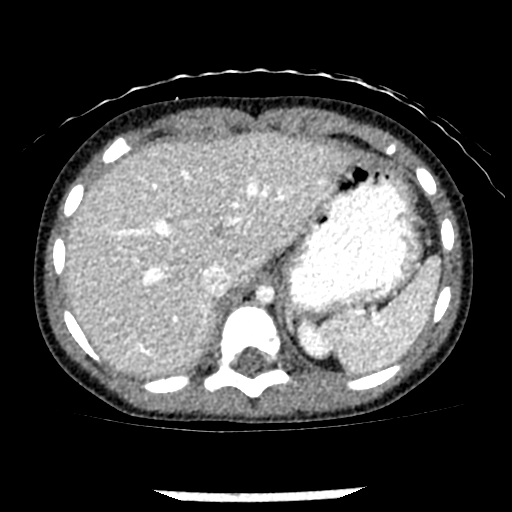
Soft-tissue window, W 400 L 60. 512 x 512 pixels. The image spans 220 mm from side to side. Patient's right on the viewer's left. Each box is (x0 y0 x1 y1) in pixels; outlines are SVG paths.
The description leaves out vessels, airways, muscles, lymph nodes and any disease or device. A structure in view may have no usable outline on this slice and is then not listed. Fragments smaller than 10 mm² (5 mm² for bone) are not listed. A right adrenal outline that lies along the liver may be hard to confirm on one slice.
Axial CT image, 3-year-old female, with intravenous and oral contrast.
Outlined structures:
Liver: outline M256 132L298 136L329 144L355 156L325 189L288 244L215 303L207 346L195 366L159 378L138 377L115 369L84 333L68 296L66 250L69 229L89 188L111 165L150 146Z
Spleen: outline M434 254L441 258L437 292L430 316L414 343L388 365L360 374L347 373L320 325L338 312H373L385 307L409 284L426 259Z
Stomach: outline M362 158L388 162L416 188L415 207L423 229L421 261L407 283L386 303L343 309L315 320L299 319L282 275V260L326 192L350 165Z
Left adrenal gland: (284 296 294 336)
Left kidney: (297 321 332 360)
Bones: (53 238 65 273); (64 184 83 216); outline M66 311L69 312L75 319L83 332L87 342L97 355L98 359H95L88 354L74 339L67 328L64 320V313Z; (103 138 130 163); (145 376 187 393); outline M247 306L262 310L270 317L279 339V347L273 358L257 347L248 345L234 356L228 366L251 379L278 369L282 370L289 379L285 383L269 385L259 395L253 397L234 386H222L211 391L205 387L204 382L220 368L222 358L220 344L226 321L235 310Z; outline M395 365L399 366V369L389 379L374 387L358 390L352 389L348 385V383L351 381Z; (416 168 436 194); (434 287 450 321); (441 219 454 249)
Skin surface: outline M289 95L331 97L373 108L412 131L444 165L462 197L472 243L471 298L457 341L441 364L405 395L381 409L354 417L285 424L190 423L149 420L118 411L85 389L61 367L48 348L38 323L33 286L36 239L44 205L57 176L99 127L136 106L189 96Z